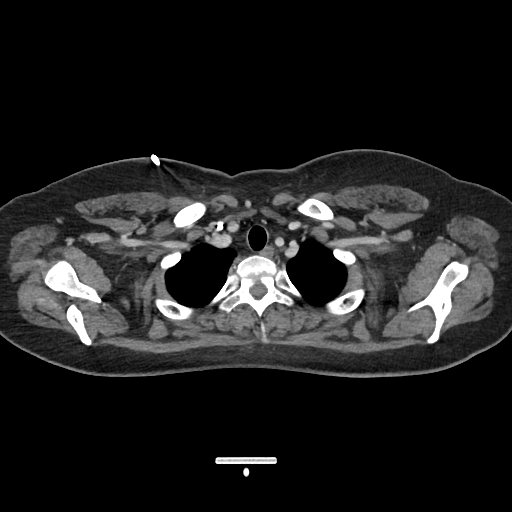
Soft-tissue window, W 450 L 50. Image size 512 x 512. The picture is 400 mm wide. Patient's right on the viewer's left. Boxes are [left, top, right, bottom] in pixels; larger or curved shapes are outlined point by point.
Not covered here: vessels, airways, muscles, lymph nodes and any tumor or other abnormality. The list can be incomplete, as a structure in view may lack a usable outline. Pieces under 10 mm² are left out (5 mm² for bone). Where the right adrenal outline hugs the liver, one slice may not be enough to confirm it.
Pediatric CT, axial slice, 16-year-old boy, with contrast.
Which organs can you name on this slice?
Spinal canal, right lung, left lung and esophagus.
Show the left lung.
Outline 307,241 316,242 326,248 345,267 345,282 339,292 334,297 320,304 311,303 302,295 290,279 286,268 288,262.
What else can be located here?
- Spinal canal: [250, 283, 266, 297]
- Right lung: outline 200,244 207,244 220,250 228,248 235,254 227,268 225,280 215,295 202,305 185,305 168,290 166,273 182,259 184,254
- Esophagus: [261, 245, 274, 257]
- Skeleton: outline 60,261 68,263 75,272 78,280 95,291 100,299 99,302 95,302 87,298 71,296 64,291 55,290 51,288 45,282 45,277 49,270; outline 71,305 75,306 82,315 86,333 91,341 89,344 86,344 81,340 73,326 68,321 66,313; [156, 300, 191, 319]; [161, 252, 180, 268]; [174, 203, 205, 227]; outline 253,256 266,258 275,265 276,271 271,276 274,279 279,271 284,270 298,295 275,284 274,287 291,300 289,304 273,301 265,307 261,314 246,302 239,303 228,311 223,309 220,306 228,297 226,295 216,301 213,300 214,298 230,276 234,275 237,279 235,288 228,295 230,296 239,289 242,278 237,272 238,265 243,260 with a hole 256,281 262,282 267,288 267,293 260,300 254,299 248,291 249,287; [298, 198, 332, 220]; [329, 290, 363, 314]; [333, 249, 355, 264]; outline 452,262 465,265 467,267 467,274 454,286 450,293 451,308 439,329 437,339 433,342 428,342 428,339 434,332 436,323 436,317 432,307 426,304 416,309 409,310 429,295 442,272
- Outer skin contour: outline 362,149 385,150 416,158 455,178 484,186 511,200 509,335 446,369 392,377 341,377 265,367 224,367 132,377 91,375 45,361 1,337 2,204 81,170 128,158 157,156 234,175 262,168 287,169 326,154